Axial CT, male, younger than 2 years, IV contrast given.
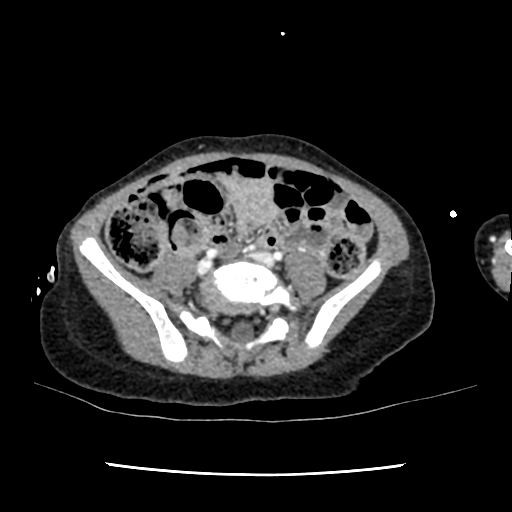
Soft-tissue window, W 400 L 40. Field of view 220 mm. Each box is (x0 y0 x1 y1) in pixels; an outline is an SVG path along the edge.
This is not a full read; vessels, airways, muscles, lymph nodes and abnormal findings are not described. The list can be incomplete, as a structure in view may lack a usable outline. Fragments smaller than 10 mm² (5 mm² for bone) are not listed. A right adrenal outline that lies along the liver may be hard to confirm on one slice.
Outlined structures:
| Organ or tissue | Where |
|---|---|
| Large intestine | outline M131 192L139 194L155 205L165 234V251L158 263L146 272L135 270L119 262L112 255L104 240V227L111 210Z; (323 235 366 278); 9.5 cm² |
| Small intestine | outline M234 156L257 158L333 178L370 214L373 221L371 237L364 242L354 235L340 234L329 243L321 260L305 252L287 258L280 249H260L255 243H246L235 257L229 259L223 258L220 251L212 246L195 256L170 251L157 204L135 189L162 173Z; 31.5 cm² |
| Bones | outline M88 238L93 239L97 243L114 269L126 281L161 304L169 320L183 339L186 354L181 360L173 361L164 354L156 326L146 309L132 295L102 273L83 254L80 248L82 243Z; (181 312 214 337); (204 263 288 304); (262 319 287 341); outline M373 262H377L379 265V272L377 275L340 308L326 330L321 341L315 346L309 345L307 342V336L322 306L330 298L357 279Z; (505 240 511 253) |
| Skin surface | outline M258 134L289 136L315 146L388 194L411 217L423 239L433 280V311L427 326L356 387L331 399L188 407L105 395L75 385L58 373L42 346L40 310L46 288L62 264L57 251L60 236L74 215L97 192L173 144L202 136L245 137Z; (474 218 511 289) |